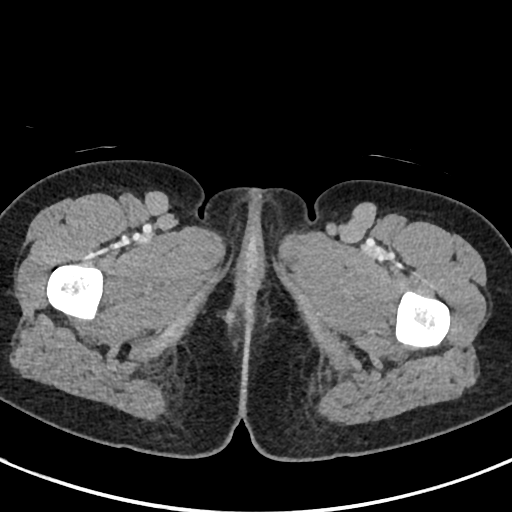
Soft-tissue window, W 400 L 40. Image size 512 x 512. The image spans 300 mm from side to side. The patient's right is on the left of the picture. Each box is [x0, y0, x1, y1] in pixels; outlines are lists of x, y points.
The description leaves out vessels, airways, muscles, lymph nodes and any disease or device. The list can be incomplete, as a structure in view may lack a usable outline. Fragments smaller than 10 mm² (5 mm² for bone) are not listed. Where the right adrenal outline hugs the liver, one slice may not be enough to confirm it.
Axial CT, 12-year-old female, with contrast.
Outlined structures:
The right proximal femur is at outline 65,265 97,268 100,271 102,275 102,292 92,318 75,317 54,307 50,303 47,296 48,280 57,268. Left proximal femur at outline 406,292 413,292 429,300 437,300 447,307 450,318 449,328 439,343 417,346 403,343 397,339 397,312 402,296. Outer skin contour at outline 96,160 146,160 169,164 189,174 209,192 244,186 277,187 313,200 342,182 378,180 436,192 471,207 510,241 511,246 510,407 450,435 405,449 370,457 294,463 265,456 243,433 236,434 219,451 192,459 112,449 71,437 2,405 1,209 42,178.